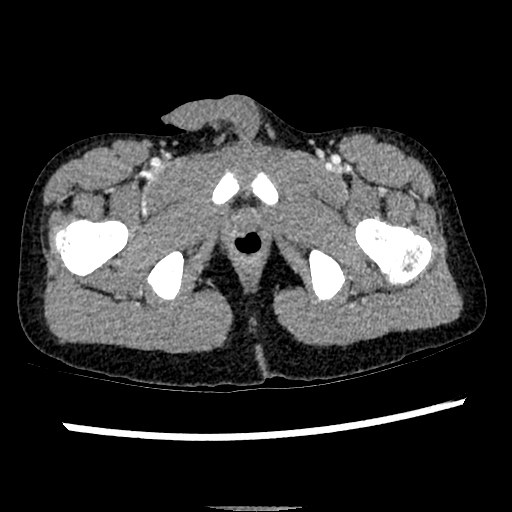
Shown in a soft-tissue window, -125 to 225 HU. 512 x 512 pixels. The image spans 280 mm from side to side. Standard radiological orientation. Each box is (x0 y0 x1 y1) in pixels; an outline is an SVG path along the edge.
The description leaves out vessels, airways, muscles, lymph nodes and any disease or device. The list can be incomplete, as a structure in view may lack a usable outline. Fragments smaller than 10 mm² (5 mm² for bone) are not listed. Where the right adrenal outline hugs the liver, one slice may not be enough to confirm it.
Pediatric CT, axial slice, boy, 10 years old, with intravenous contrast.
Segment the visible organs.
[{"structure": "rectum", "location": ["outline M251 231H260L262 233L264 239V250L259 257L255 259H246L240 256L234 250L232 246V237L234 234H241Z"]},
{"structure": "prostate gland", "location": ["outline M246 206H251L256 210L259 216V223L254 229L240 231L236 229L232 224L231 214L234 210Z"]},
{"structure": "upper right femur", "location": ["outline M83 219L92 222L121 221L127 227L128 240L119 252L98 268L86 276H79L70 272L64 265L56 249L54 235L67 224Z"]},
{"structure": "upper left femur", "location": ["outline M365 218H376L393 225L406 227L425 237L430 242L432 249L431 257L425 268L407 283L391 284L388 276L380 271L355 239L354 229Z"]},
{"structure": "remaining bones", "location": ["outline M174 251H178L183 258V269L180 288L172 299H164L154 291L147 278L155 265L168 254Z", "outline M228 172L233 175L239 187L237 191L226 201L217 204L212 199L213 191L220 180Z", "outline M260 173H263L266 176L278 194L277 200L273 204L266 203L253 191L252 182Z", "outline M313 250L320 251L334 260L340 267L344 276V281L341 287L328 299H320L313 289L309 264V256Z"]},
{"structure": "body surface (skin)", "location": ["outline M228 95L251 98L302 130L319 132L352 126L381 127L405 134L426 148L449 183L481 272L485 312L478 327L456 341L370 371L335 379L274 380L249 386L171 387L139 383L70 367L40 351L29 340L20 322L17 289L24 211L42 169L58 152L85 138L119 132H160L170 114L179 106Z"]}]